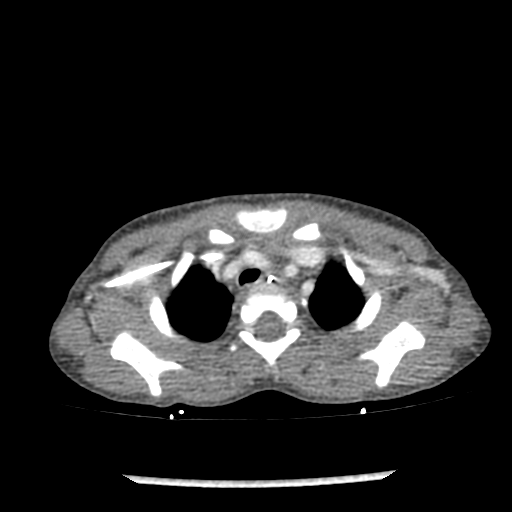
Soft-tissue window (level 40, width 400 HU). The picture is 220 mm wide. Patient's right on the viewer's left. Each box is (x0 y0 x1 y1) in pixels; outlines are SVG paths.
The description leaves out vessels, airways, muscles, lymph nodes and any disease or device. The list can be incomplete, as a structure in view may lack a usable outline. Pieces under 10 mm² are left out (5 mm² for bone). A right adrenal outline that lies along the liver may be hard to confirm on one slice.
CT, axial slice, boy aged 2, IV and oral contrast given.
Anatomy:
Right lung: outline M197 264L208 270L233 297L229 318L223 331L210 341H196L177 331L170 323L166 309V302L173 290L188 270Z. The spinal canal is at (255 313 281 338). The esophagus is at (263 269 283 284). Left lung at outline M330 261L340 264L345 269L363 297V305L358 314L348 323L335 329H325L319 325L312 316L308 305L318 277Z. Bones at outline M124 332L138 341L157 358L164 361H172L180 366L177 369L172 368L164 370L158 375V383L160 387L159 394L154 395L151 392L146 380L129 363L120 359H115L112 356L110 352L112 344L116 338Z; (150 297 171 336); (172 252 191 284); (209 229 233 243); (237 209 286 231); outline M255 294L280 295L286 302H292L296 308V316L294 319L297 322L295 327L299 331V335L275 358L272 364L245 342L239 334L245 330V323L241 318L242 306L246 305L248 299Z with a hole M266 309L275 311L289 322L286 335L274 342L256 340L251 334L253 330L251 327L252 322Z; (293 223 319 240); (344 252 364 284); (357 292 380 329); outline M404 321L413 326L422 335L424 338L423 345L420 348L406 351L390 374L386 384L379 386L376 383L379 366L372 359L362 358L361 356L367 351L373 350L385 335Z. Skin surface at outline M256 192H311L337 196L380 208L412 224L457 269L471 289L489 326V337L483 350L466 367L434 387L399 399L349 405H324L267 392L218 407H193L185 403L144 407L97 395L73 381L58 366L50 349V334L56 317L76 279L119 228L143 214L167 206L214 196Z.